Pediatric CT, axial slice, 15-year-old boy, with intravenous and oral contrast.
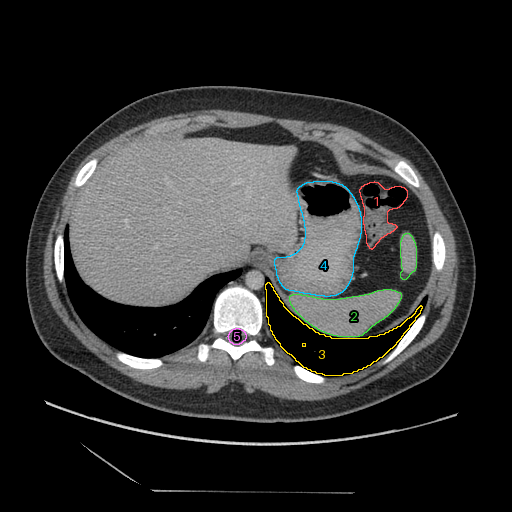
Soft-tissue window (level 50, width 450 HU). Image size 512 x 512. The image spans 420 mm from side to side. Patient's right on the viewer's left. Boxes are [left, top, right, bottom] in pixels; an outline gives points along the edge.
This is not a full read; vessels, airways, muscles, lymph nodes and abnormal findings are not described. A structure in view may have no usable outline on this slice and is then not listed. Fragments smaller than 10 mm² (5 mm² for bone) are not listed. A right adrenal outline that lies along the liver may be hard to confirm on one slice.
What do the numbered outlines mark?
1: large intestine
2: spleen
3: left lung
4: stomach
5: spinal canal
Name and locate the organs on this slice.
Spinal canal: outline 235,328 243,330 246,334 245,340 239,344 233,344 229,341 227,336 229,332
Right lung: outline 66,242 81,281 102,298 124,306 173,306 217,274 233,270 238,270 239,274 218,289 207,320 194,339 170,353 140,357 97,335 74,308 64,275
Left lung: outline 267,282 294,316 316,332 332,338 367,338 383,334 399,326 420,305 422,308 401,338 382,357 352,373 324,375 303,367 275,339 266,316
Esophagus: outline 257,248 264,249 267,252 266,261 262,265 255,265 250,261 251,253
Liver: outline 143,137 216,137 254,145 296,146 286,177 296,206 293,246 283,253 258,242 250,243 243,262 206,275 172,303 126,303 101,294 76,269 70,213 79,192 106,156 116,148
Spleen: outline 383,289 400,292 399,302 387,316 359,336 337,336 321,331 305,321 289,301 289,296 292,294 339,299; outline 405,233 409,233 415,242 416,267 415,270 406,279 402,279 400,277 400,272 402,270 400,257 400,241 403,234
Stomach: outline 313,181 342,184 352,194 360,211 361,233 353,257 352,276 346,288 336,295 288,290 276,275 274,259 295,253 304,242 304,221 296,190
Large intestine: outline 374,181 378,182 385,189 394,186 404,187 407,190 407,197 399,207 390,209 387,212 387,221 395,224 397,227 382,237 371,249 366,243 363,224 364,207 359,189 364,184
Bones: outline 58,237 61,237 63,248 63,269 61,279 58,276 54,259 54,248; outline 92,160 95,160 95,168 91,175 81,185 76,185 75,182 79,171; outline 121,354 148,360 159,360 161,364 157,367 150,369 134,368 119,359 118,356; [198, 345, 208, 361]; outline 218,338 224,340 233,346 241,346 245,343 254,340 261,348 270,348 272,350 271,356 273,359 273,363 271,365 267,363 265,360 265,353 261,350 247,351 238,358 234,359 225,350 215,348 212,346; outline 236,287 247,290 259,302 261,308 261,325 255,334 248,333 240,327 222,332 216,330 214,325 216,301 224,291; outline 296,366 299,366 321,377 322,381 315,383 303,380 297,375 294,369; outline 422,316 424,317 424,320 418,332 402,350 387,361 387,359 397,348 401,340 414,323; outline 401,161 404,162 415,172 418,181 417,186 407,182 395,170 396,166; outline 437,233 441,237 445,248 445,257 440,269 436,267 433,260 433,242 434,236
Skin surface: outline 195,86 245,86 345,100 392,118 421,141 437,163 457,203 469,233 475,261 473,298 465,327 451,356 434,375 392,399 336,419 291,425 239,423 180,417 138,405 101,387 47,349 36,331 28,305 26,251 34,214 49,181 66,157 98,125 120,109 159,92